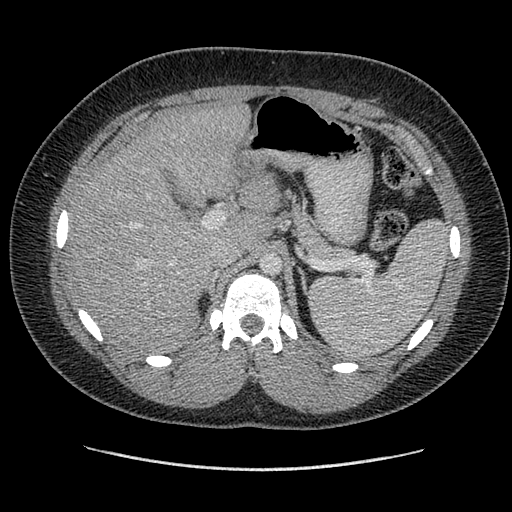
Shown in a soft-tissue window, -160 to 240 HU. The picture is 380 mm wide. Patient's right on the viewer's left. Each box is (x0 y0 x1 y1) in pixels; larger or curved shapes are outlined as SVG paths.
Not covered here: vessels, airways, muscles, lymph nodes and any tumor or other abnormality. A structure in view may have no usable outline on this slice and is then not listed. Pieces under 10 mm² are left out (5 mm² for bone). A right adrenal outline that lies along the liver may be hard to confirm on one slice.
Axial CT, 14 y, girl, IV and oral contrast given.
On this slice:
| Structure | Location |
|---|---|
| Spinal canal | outline M252 314L259 317L262 320V324L258 332L254 334H248L243 330L242 322L247 316Z |
| Liver | outline M210 103L248 104L250 120L240 155L249 175V195L256 204L271 213L272 227L259 245L221 268L201 290L198 295L200 323L188 340L168 351H142L116 338L88 308L70 264V226L80 197L96 172L152 119L167 110Z; 186.5 cm² |
| Spleen | outline M432 218L444 222L447 227V254L437 290L417 323L392 347L374 355L350 353L330 345L312 319L308 302L312 282L323 276L355 279L378 276L388 268L405 235L422 220Z; 59.0 cm² |
| Stomach | outline M275 94H288L305 100L350 129L367 146L372 162L368 209L363 235L353 245H341L320 229L314 219V199L302 170L281 169L247 156V140L256 111L265 98Z; 60.1 cm² |
| Pancreas | outline M285 190L292 192L296 196L297 206L327 245L354 254L370 256L378 263L376 267L363 275H358L344 269H319L312 267L294 236L291 222V208Z; 13.4 cm² |
| Large intestine | outline M384 209L397 210L402 212L406 215L408 219V225L404 234L393 246L384 250L375 251L372 248L371 244L374 218L378 211Z; outline M388 146L398 147L422 176V180L414 188L410 197L401 191H396L391 188L382 177V167L379 156L382 149Z; 14.6 cm² |
| Bones | outline M63 211H65L67 214L68 231L66 240L63 245L59 247L56 240V232L57 223Z; outline M80 310H83L87 313L98 327L102 337L101 340L97 339L86 328L79 316Z; outline M151 355L165 356L169 358L170 362L165 366H152L146 360Z; outline M247 274L267 278L275 285L280 297V312L286 313L293 321L297 335L295 338H291L280 325L277 326L282 344L279 351H273L274 345L267 336L252 343L251 339L263 329L265 323L261 316L253 312L239 319L240 327L249 339L244 340L236 336L229 342L227 349L222 346L225 332L223 324L220 322L215 329H212L210 324L212 312L215 309L220 311L223 309L231 284Z; outline M348 362L354 363L357 366L351 372H339L333 368V366L337 363Z; outline M427 320L432 321V325L429 331L416 345L408 349L410 339L422 324Z; (426 170 430 173); outline M453 227L457 229L460 240V248L457 256L453 254L449 244L450 233Z |
| Skin surface | outline M204 46L336 52L385 62L409 72L436 90L474 136L489 165L510 225V283L497 321L485 342L453 376L422 399L373 421L322 431H282L259 427L214 429L159 423L119 411L86 395L50 365L33 341L14 296L8 244L14 201L31 159L54 127L86 95L111 76L150 56Z |